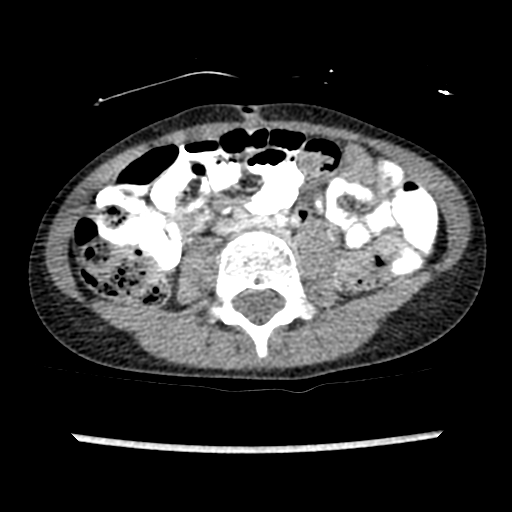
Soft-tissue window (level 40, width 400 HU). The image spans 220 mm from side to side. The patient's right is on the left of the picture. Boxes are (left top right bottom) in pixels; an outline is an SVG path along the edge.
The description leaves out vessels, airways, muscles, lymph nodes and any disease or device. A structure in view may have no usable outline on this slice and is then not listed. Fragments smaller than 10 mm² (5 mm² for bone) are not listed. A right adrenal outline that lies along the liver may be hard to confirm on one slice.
Transverse CT slice, female, 4 years old, IV and oral contrast given.
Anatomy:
Small intestine: outline M265 125L300 130L305 134L294 157L302 179L295 200L287 208L271 214H259L238 205L224 206L206 228L180 241V259L172 267H165L137 241L111 240L101 233L94 217L96 197L127 163L140 154L167 142L213 130Z; outline M374 152L409 172L429 192L436 205L437 231L431 255L422 267L407 275L394 276L387 258L371 245L360 249L345 246L340 229L316 210L317 200L331 179L344 178L370 186L377 176Z. Large intestine: outline M84 215L93 218L97 231L106 240L140 244L157 259L171 285V296L165 304L150 308L116 303L79 283L70 262L67 240L74 221Z; outline M313 136L351 142L363 147L371 154L375 177L368 184L349 177L328 178L315 202L314 222L307 227L299 228L291 221L292 207L304 179L298 168L297 154L301 144Z; (344 254 390 295). Skeleton: outline M254 231L276 237L290 249L305 296L303 303L312 308L309 318L297 316L286 324L276 326L267 338L266 354L262 357L258 355L251 336L240 325L227 324L212 311V308H220L224 303L216 291L222 251L232 237Z with a hole M247 287H271L286 299V304L268 322L257 326L235 311L230 303L238 292Z. The outer skin contour is at outline M271 103L312 104L347 114L417 144L440 158L461 177L479 208L486 240L483 278L462 318L432 343L402 357L296 381L214 380L133 373L93 363L59 342L35 309L29 286V260L41 220L65 184L114 144L178 112L207 104Z.